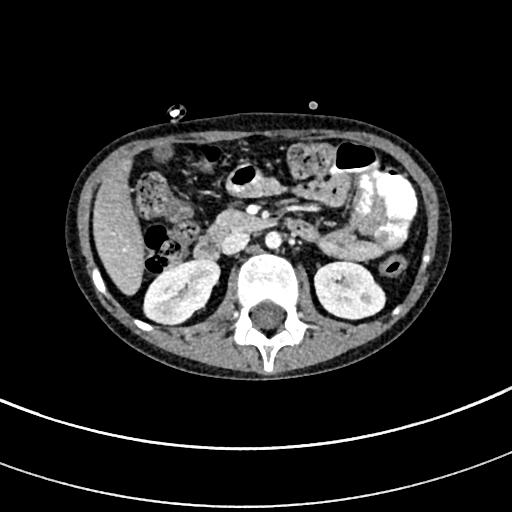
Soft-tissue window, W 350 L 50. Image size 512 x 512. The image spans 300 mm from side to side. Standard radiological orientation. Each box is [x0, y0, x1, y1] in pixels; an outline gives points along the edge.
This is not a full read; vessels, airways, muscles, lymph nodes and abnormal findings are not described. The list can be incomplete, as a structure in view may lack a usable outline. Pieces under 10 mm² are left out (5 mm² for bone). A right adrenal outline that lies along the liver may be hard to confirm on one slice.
Axial CT, girl aged 10, with contrast.
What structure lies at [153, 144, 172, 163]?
Gallbladder.
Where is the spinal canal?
At [252, 304, 282, 329].
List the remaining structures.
- Liver: outline 128,158 132,161 127,191 143,248 141,282 137,291 131,295 122,292 107,272 93,235 93,211 100,186 108,172
- Pancreas: outline 229,209 239,210 254,218 267,219 276,217 278,219 273,225 263,229 249,232 235,231 224,236 221,236 216,231 209,230 208,229 210,225 216,217 223,211
- Duodenum: [193, 232, 221, 260]; [287, 219, 320, 242]
- Small intestine: outline 344,140 373,147 379,160 397,168 417,195 417,211 406,241 398,249 387,251 380,257 366,261 339,259 326,254 318,246 321,237 348,221 353,191 341,206 335,208 289,192 242,198 226,191 229,173 243,163 259,167 265,176 275,177 287,187 312,180 321,182 332,168 337,146
- Large intestine: outline 145,172 159,173 166,180 171,193 193,207 193,219 200,228 196,238 188,247 187,256 181,262 157,274 150,273 144,266 148,251 144,245 143,232 146,226 152,223 162,223 169,229 173,224 162,216 147,219 139,214 136,185 139,177; [199, 145, 222, 173]; [287, 143, 334, 180]; [379, 254, 406, 277]
- Right kidney: outline 200,259 213,261 220,268 219,277 212,287 206,303 195,310 186,320 177,324 163,324 150,319 144,313 143,302 153,280 171,268
- Left kidney: outline 335,261 358,264 370,273 385,296 384,305 379,311 367,317 349,319 331,313 322,305 315,290 314,275 320,268
- Bones: [93, 270, 104, 291]; [135, 320, 151, 330]; outline 263,254 281,258 291,266 297,283 295,312 297,318 307,326 298,343 284,345 276,352 270,371 264,369 263,357 255,345 239,344 234,338 236,323 244,307 238,295 240,270 251,258 with a hole 265,298 278,303 288,313 286,328 271,339 267,339 254,329 247,316 248,309; [394, 309, 398, 313]; [424, 255, 429, 261]
- Skin surface: outline 240,112 287,112 360,120 408,142 438,176 451,214 451,248 447,265 421,312 400,335 378,351 338,369 289,379 244,381 197,375 165,365 127,344 100,318 78,286 66,250 64,225 76,179 92,157 113,140 140,128